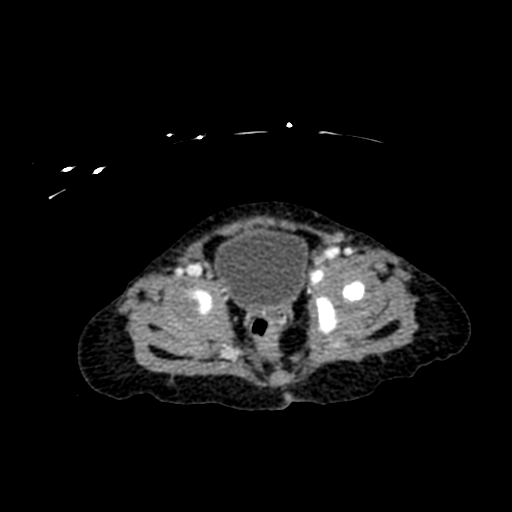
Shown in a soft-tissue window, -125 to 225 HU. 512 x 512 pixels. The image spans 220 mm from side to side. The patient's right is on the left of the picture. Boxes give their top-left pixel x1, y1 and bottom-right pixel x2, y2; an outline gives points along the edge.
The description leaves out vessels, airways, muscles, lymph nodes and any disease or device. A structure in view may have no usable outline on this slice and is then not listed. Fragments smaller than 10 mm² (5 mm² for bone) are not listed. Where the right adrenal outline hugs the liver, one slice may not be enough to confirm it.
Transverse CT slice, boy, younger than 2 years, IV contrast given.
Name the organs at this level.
Urinary bladder, rectum and left femoral head.
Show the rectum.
Outline [288, 306, 292, 307, 293, 316, 280, 336, 279, 348, 281, 359, 276, 364, 267, 363, 260, 356, 253, 340, 246, 331, 244, 326, 246, 314, 248, 312, 259, 312, 269, 309, 285, 308].
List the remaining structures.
Urinary bladder: outline [252, 229, 292, 233, 306, 242, 303, 284, 297, 297, 288, 305, 247, 309, 231, 296, 219, 277, 215, 264, 218, 246]
Left femoral head: x1=342 y1=280 x2=365 y2=301
Other bones: x1=194 y1=291 x2=210 y2=313; x1=312 y1=270 x2=322 y2=282; x1=316 y1=297 x2=336 y2=332
Skin surface: outline [259, 201, 290, 202, 313, 209, 374, 238, 435, 278, 454, 295, 466, 313, 469, 333, 465, 344, 455, 354, 390, 381, 357, 399, 271, 414, 247, 413, 217, 405, 177, 404, 150, 397, 117, 398, 93, 388, 84, 378, 77, 356, 81, 332, 90, 318, 148, 263, 199, 221, 225, 208]